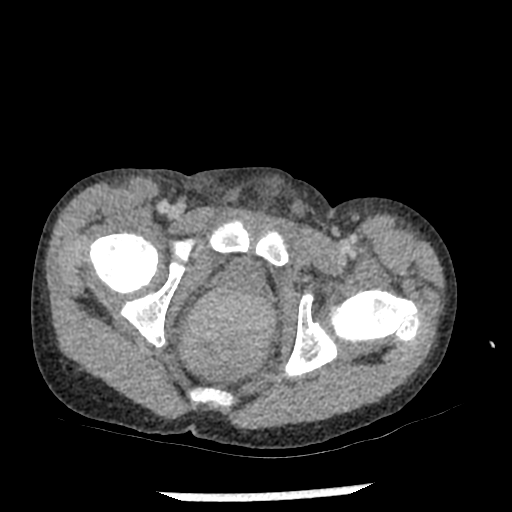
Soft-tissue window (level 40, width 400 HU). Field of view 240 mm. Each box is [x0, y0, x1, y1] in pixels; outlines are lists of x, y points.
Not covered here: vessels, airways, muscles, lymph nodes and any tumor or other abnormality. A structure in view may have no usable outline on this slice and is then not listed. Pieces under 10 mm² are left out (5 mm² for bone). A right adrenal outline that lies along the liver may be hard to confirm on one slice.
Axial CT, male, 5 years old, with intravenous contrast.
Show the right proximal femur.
Outline 115,234 130,234 140,237 147,241 156,253 156,264 150,279 145,284 128,291 119,291 104,282 96,271 91,256 92,245 95,241; 6.6 cm².
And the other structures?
- Rectum: outline 222,286 250,290 265,297 277,315 273,342 262,365 247,377 230,382 210,381 195,375 185,366 179,352 180,334 190,309 207,291; 16.5 cm²
- Prostate: [226, 273, 260, 288]
- Urinary bladder: [230, 257, 263, 275]; 1.1 cm²
- Left proximal femur: outline 365,291 384,292 395,298 412,302 416,309 414,315 417,319 415,333 408,339 398,336 394,330 386,335 367,338 350,338 338,334 332,321 333,310 346,300; 7.3 cm²
- Other bones: outline 173,262 182,266 184,270 165,311 163,324 164,342 160,346 156,346 123,316 121,311 127,302 157,292 167,281 170,265; [175, 240, 192, 260]; [191, 389, 231, 404]; [210, 221, 249, 252]; [256, 232, 288, 265]; outline 307,294 312,297 310,309 311,320 317,323 333,342 336,347 336,355 330,361 310,371 297,375 289,375 285,367 296,341 300,302 302,297
- Skin surface: outline 237,167 268,167 283,171 335,201 362,197 394,200 416,211 434,228 447,249 456,281 451,335 434,372 419,391 391,415 326,442 286,450 245,449 185,435 144,433 94,420 69,408 54,394 40,371 31,330 30,304 36,252 44,225 55,205 78,182 107,170 153,168 197,172